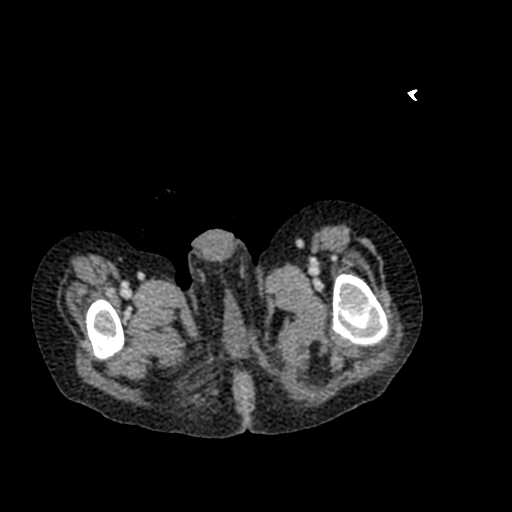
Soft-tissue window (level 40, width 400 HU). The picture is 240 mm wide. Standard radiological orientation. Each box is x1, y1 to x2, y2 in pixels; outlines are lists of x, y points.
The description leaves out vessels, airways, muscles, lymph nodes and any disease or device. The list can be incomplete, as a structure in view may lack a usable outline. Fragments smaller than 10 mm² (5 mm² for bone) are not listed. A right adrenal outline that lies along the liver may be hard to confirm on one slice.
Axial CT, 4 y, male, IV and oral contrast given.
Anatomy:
| Label | Position |
|---|---|
| Rectum | outline [237, 372, 247, 372, 251, 375, 254, 388, 253, 392, 247, 397, 239, 396, 234, 391, 233, 379] |
| Skeleton | outline [98, 300, 106, 301, 114, 309, 120, 320, 123, 332, 122, 346, 117, 351, 104, 358, 100, 358, 94, 353, 86, 323, 86, 316, 90, 306]; outline [342, 274, 360, 279, 369, 288, 385, 314, 387, 330, 377, 341, 367, 344, 355, 343, 333, 328, 334, 286, 336, 279] |
| Outer skin contour | outline [322, 200, 351, 202, 378, 216, 404, 245, 417, 275, 422, 299, 422, 320, 417, 340, 395, 377, 376, 397, 325, 423, 298, 431, 204, 438, 114, 421, 70, 399, 57, 386, 38, 346, 31, 314, 34, 276, 45, 254, 57, 242, 82, 231, 106, 231, 181, 264, 196, 239, 208, 231, 223, 230, 251, 248, 260, 248, 290, 216] |